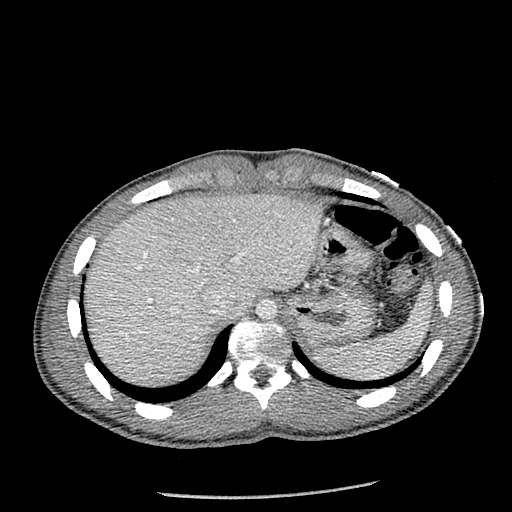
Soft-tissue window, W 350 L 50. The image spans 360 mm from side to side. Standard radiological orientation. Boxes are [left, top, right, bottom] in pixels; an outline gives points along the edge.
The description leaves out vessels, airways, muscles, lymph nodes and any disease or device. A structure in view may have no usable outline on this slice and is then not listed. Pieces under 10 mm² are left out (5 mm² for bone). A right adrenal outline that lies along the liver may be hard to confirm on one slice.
Transverse CT slice, 15-year-old male.
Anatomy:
Liver: outline 202,194 273,195 308,200 319,205 322,209 320,232 308,269 297,286 258,294 239,319 215,335 202,364 186,379 165,386 128,383 103,365 90,341 84,312 84,290 90,266 105,238 127,218 173,198. The right lung is at outline 225,330 227,331 227,347 225,350 225,357 219,368 194,391 175,399 169,399 167,401 143,401 137,399 115,387 97,366 97,363 99,362 115,378 136,388 148,388 151,390 170,388 187,381 203,367 212,351 216,339. Vertebral canal at outline 258,367 267,367 271,371 270,376 262,381 259,381 252,377 250,373 255,368. The stomach is at outline 347,285 363,286 377,299 377,321 367,335 342,343 322,343 299,334 285,322 279,304 282,296 296,293 326,293; outline 330,228 352,234 368,248 372,255 372,261 365,271 361,273 345,273 325,267 318,261 317,248 320,238 322,234. Left lung: outline 296,348 298,348 301,351 301,353 318,370 324,374 341,380 349,380 352,382 378,383 399,375 400,376 395,380 385,384 379,384 377,386 341,387 339,385 334,385 327,381 319,379 311,373 296,356. Spleen: outline 427,277 430,278 433,287 431,315 418,351 403,366 381,375 356,377 329,371 312,357 310,348 313,347 354,344 396,330 412,311 419,290. Large bowel: outline 334,203 386,212 399,219 414,233 424,249 427,266 420,282 408,295 393,297 383,291 378,275 377,253 362,239 326,219 327,208. The small bowel is at [336, 275, 360, 284]. The bone is at outline 72,300 76,302 79,308 79,316 81,322 80,328 75,335 72,334 68,324 68,304; outline 87,238 93,239 95,244 88,260 82,268 76,272 74,270 74,262 76,255 80,246; outline 87,364 93,365 107,382 110,393 110,396 108,398 105,397 91,382 85,370 85,366; outline 162,181 167,182 170,188 170,191 168,193 145,201 134,200 134,197 139,192; outline 139,403 164,406 168,408 171,411 171,413 167,417 162,419 150,419 141,415 137,411 136,406; outline 226,363 230,364 231,366 230,373 222,381 212,385 210,381; outline 256,320 271,321 279,326 279,330 276,332 263,330 256,331 251,335 242,335 237,341 234,351 232,351 229,347 230,337 238,324 250,323; outline 246,360 254,361 256,363 255,366 248,373 250,377 253,379 254,384 257,388 264,389 268,387 270,385 270,379 280,368 283,369 290,377 288,383 275,391 270,396 265,407 261,406 257,398 253,394 247,391 243,391 235,385 234,382 238,369; [272, 342, 281, 360]; [293, 362, 306, 376]; outline 346,180 352,180 368,186 374,189 377,192 377,195 375,197 370,197 346,191 343,188 344,182; outline 383,388 392,388 394,390 393,395 383,403 372,407 364,407 358,403 361,397; outline 419,225 425,226 436,237 441,249 441,252 439,254 436,254 428,249 420,239 416,232 416,228; outline 436,340 438,340 441,343 441,350 433,365 425,373 423,371 422,363 424,354 431,343; outline 444,282 446,282 451,288 451,308 447,314 443,312 440,306 440,287. Body surface (skin): outline 286,149 317,152 387,176 433,210 458,236 479,282 483,318 477,343 450,385 414,415 383,429 353,437 328,441 270,437 241,445 197,449 170,449 132,441 83,417 59,400 44,383 36,365 34,316 52,261 76,225 124,184 180,160 215,150.